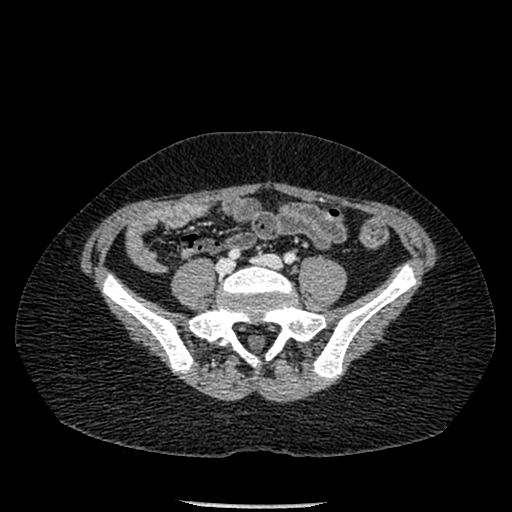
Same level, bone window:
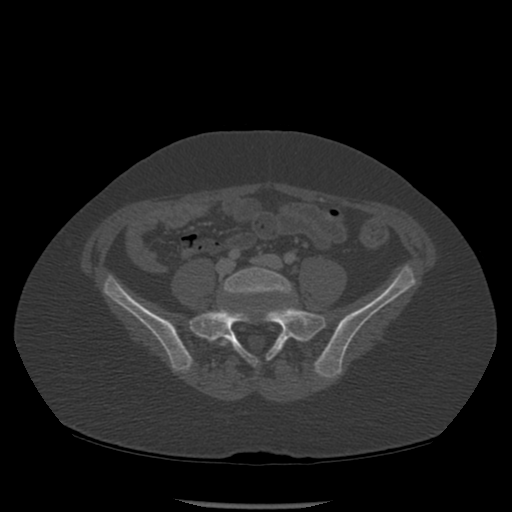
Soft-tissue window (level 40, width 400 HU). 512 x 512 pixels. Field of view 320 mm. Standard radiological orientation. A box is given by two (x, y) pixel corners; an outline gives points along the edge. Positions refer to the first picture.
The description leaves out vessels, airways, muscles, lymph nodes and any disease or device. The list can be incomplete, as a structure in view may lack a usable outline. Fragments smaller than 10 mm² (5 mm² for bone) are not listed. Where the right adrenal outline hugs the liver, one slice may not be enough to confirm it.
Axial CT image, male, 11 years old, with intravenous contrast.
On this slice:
- Small bowel: outline (185, 203) (204, 203) (211, 204) (212, 206) (203, 214) (179, 227) (171, 228) (156, 225) (146, 230) (142, 234) (143, 239) (155, 253) (155, 259) (166, 266) (168, 270) (165, 272) (150, 272) (137, 267) (128, 257) (124, 246) (124, 231) (128, 224) (137, 217) (152, 210); outline (233, 197) (254, 198) (271, 213) (275, 213) (281, 204) (287, 202) (337, 209) (345, 219) (347, 237) (332, 247) (318, 249) (305, 236) (288, 233) (260, 239) (248, 249) (199, 253) (182, 258) (178, 253) (177, 241) (187, 231) (200, 232) (222, 240) (251, 227) (247, 222) (233, 220) (222, 211) (222, 202)
- Large bowel: (360, 218)-(389, 248)
- Bone: outline (109, 276) (146, 309) (168, 320) (173, 325) (192, 360) (187, 369) (177, 370) (172, 367) (169, 356) (156, 336) (132, 313) (104, 292) (104, 283); outline (221, 309) (230, 313) (241, 313) (248, 318) (247, 320) (235, 321) (231, 325) (231, 329) (241, 346) (258, 360) (255, 365) (243, 357) (234, 348) (229, 340) (227, 340) (225, 344) (222, 344) (222, 337) (218, 337) (211, 341) (205, 337) (197, 335) (190, 328) (190, 321) (197, 316) (208, 312) (219, 311); (224, 267)-(290, 293); outline (284, 308) (293, 308) (322, 316) (325, 325) (306, 341) (289, 337) (281, 348) (270, 359) (267, 359) (266, 355) (282, 331) (282, 327) (278, 323) (274, 321) (268, 321) (264, 318) (270, 311) (281, 310); outline (405, 266) (411, 269) (415, 283) (383, 305) (361, 325) (345, 349) (341, 362) (341, 371) (332, 377) (326, 377) (315, 371) (314, 363) (328, 344) (338, 323) (349, 313) (376, 298)
- Body surface (skin): outline (251, 130) (310, 134) (373, 158) (434, 204) (472, 250) (491, 297) (495, 340) (472, 391) (451, 420) (435, 435) (400, 447) (337, 457) (298, 457) (269, 452) (242, 452) (218, 458) (165, 455) (114, 445) (76, 431) (56, 415) (37, 388) (18, 349) (14, 328) (26, 281) (53, 238) (110, 183) (158, 150) (199, 134)